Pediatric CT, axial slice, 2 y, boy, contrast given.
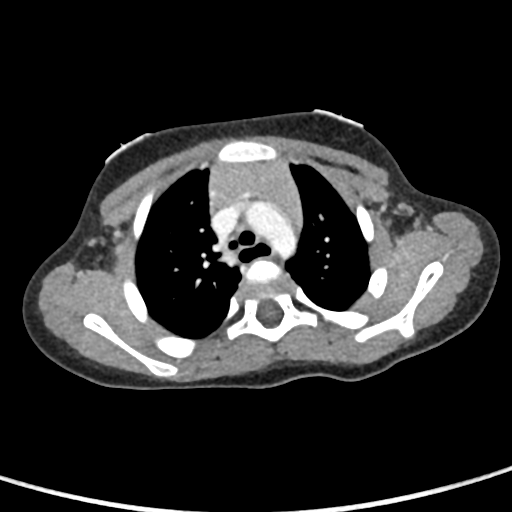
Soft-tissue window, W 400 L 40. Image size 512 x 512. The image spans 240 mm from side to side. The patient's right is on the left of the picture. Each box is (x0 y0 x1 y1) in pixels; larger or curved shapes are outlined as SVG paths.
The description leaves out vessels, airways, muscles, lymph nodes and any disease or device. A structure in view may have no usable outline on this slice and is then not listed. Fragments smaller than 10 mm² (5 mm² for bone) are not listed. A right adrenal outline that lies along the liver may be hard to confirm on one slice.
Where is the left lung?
Outline M295 166L314 170L333 189L354 218L365 244L367 284L343 309H329L313 301L287 268L298 253L304 229L302 196L292 169Z; area 16.0 cm².
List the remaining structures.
- Vertebral canal: (257 300 283 326)
- Right lung: outline M193 170L207 173L209 226L216 238L211 249L219 254L222 262L236 268L240 275L225 316L212 331L201 337L180 335L157 321L148 311L136 273L138 244L152 207L174 183Z; outline M243 232H250L253 235V244H264L269 249L268 253L265 255H259L248 261L241 260L240 253L247 247L246 245L240 242V236Z; area 26.1 cm²
- Thymus: outline M279 159L287 164L297 190L301 212L298 233L294 230L288 216L274 201L252 191L245 192L229 205L212 210L210 178L211 168L215 163H251Z; area 8.1 cm²
- Esophagus: (237 240 273 263); area 1.2 cm²
- Bone: outline M90 313L99 316L110 327L112 331L131 348L148 358L173 366L176 368L175 373L170 375L155 374L144 363L122 347L105 336L86 327L84 325L83 320Z; outline M128 281L135 286L143 301L146 311V318L144 321H140L133 314L126 300L124 295V284Z; (134 194 151 236); (157 337 193 357); outline M283 294H287L289 296L292 305L299 312H306L315 315L316 324L314 326L310 324L295 325L276 340H270L254 333H241L231 339L229 338L227 331L243 318L247 300H255L257 302L255 318L265 328L272 329L277 327L283 319L284 311L275 297Z; (228 297 238 317); (246 260 278 281); outline M297 292L303 294L313 304L324 310L333 312L352 311L366 316L367 320L363 325L357 328H349L343 326L337 322L327 319L321 312L299 300L296 297Z; outline M436 261L441 264L443 268L442 273L430 290L416 305L413 311V333L411 335L406 337L397 328H391L373 335L363 341H358L355 338L356 335L362 330L379 324L398 314L414 294L424 268Z; (357 206 373 240); (368 268 387 297)
- Body surface (skin): outline M306 110H319L362 126L389 151L418 188L466 206L489 223L499 246V269L487 304L466 329L444 343L370 377L353 381L309 377L261 389L108 387L61 367L38 348L24 321V294L38 267L71 232L98 173L110 157L127 146L176 126Z